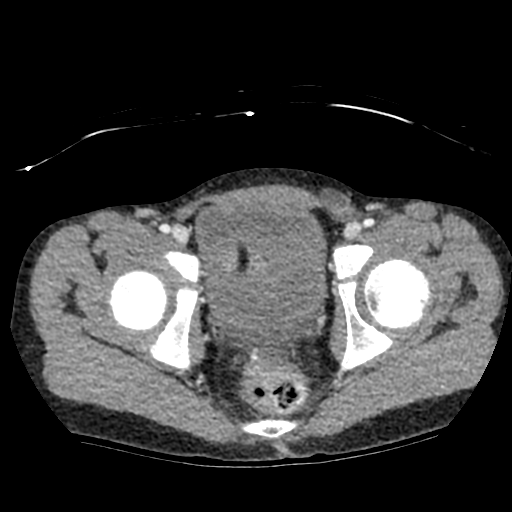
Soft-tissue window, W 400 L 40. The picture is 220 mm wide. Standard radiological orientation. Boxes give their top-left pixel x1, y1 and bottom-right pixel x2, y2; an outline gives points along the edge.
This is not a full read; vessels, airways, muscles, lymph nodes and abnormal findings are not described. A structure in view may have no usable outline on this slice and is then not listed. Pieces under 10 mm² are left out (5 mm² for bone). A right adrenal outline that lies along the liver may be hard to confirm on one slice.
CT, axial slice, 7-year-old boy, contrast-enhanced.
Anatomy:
[{"structure": "large intestine", "location": ["x1=214 y1=243 x2=269 y2=279"], "area": "3.2 cm²"},
{"structure": "urinary bladder", "location": ["outline [209, 207, 298, 211, 316, 220, 325, 245, 325, 264, 319, 309, 309, 323, 287, 333, 262, 334, 236, 326, 211, 311, 204, 292, 203, 266, 194, 236, 199, 214] with a hole [231, 239, 253, 241, 271, 254, 272, 268, 264, 280, 231, 280, 212, 271, 213, 253, 223, 242]"], "area": "22.2 cm²"},
{"structure": "rectum", "location": ["outline [264, 347, 285, 350, 289, 360, 297, 364, 303, 372, 308, 384, 308, 394, 305, 403, 297, 411, 282, 415, 266, 415, 249, 406, 242, 398, 240, 392, 242, 370, 250, 356]"], "area": "6.8 cm²"},
{"structure": "right femoral head", "location": ["outline [134, 271, 144, 271, 151, 274, 160, 281, 165, 291, 164, 307, 160, 318, 153, 325, 143, 329, 133, 329, 120, 323, 114, 316, 111, 307, 111, 295, 116, 281, 122, 275]"], "area": "4.8 cm²"},
{"structure": "left femoral head", "location": ["outline [391, 260, 401, 260, 411, 264, 425, 276, 428, 283, 429, 294, 426, 305, 419, 320, 410, 327, 391, 327, 381, 324, 373, 317, 366, 303, 365, 288, 371, 273, 379, 264]"], "area": "6.5 cm²"},
{"structure": "other bones", "location": ["outline [185, 288, 197, 292, 197, 297, 190, 317, 187, 333, 189, 363, 186, 367, 181, 368, 155, 358, 151, 352, 151, 347, 155, 344, 158, 336, 165, 329, 176, 312, 178, 291]", "x1=165 y1=252 x2=198 y2=281", "x1=244 y1=420 x2=295 y2=437", "x1=334 y1=245 x2=373 y2=278", "outline [352, 281, 356, 284, 354, 302, 359, 316, 367, 324, 385, 334, 392, 342, 384, 351, 363, 363, 351, 368, 343, 368, 342, 361, 347, 344, 347, 322, 338, 286, 339, 284]"]},
{"structure": "skin surface", "location": ["outline [252, 168, 306, 170, 372, 195, 457, 206, 482, 218, 510, 244, 511, 272, 507, 298, 510, 303, 493, 349, 471, 392, 442, 426, 416, 437, 362, 451, 238, 462, 167, 455, 82, 435, 66, 425, 49, 405, 26, 367, 12, 327, 16, 281, 22, 260, 34, 239, 50, 225, 71, 216, 111, 206, 166, 200, 217, 176]"]}]